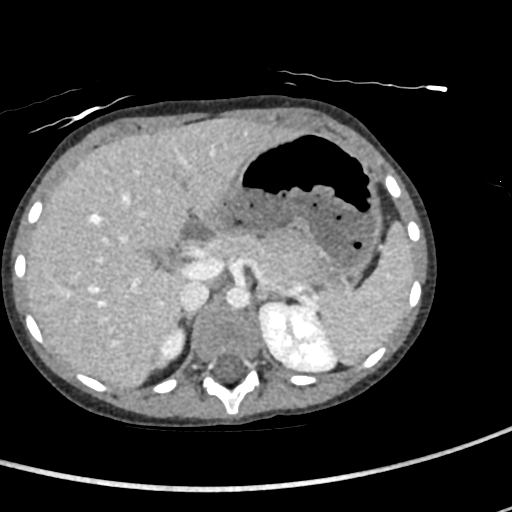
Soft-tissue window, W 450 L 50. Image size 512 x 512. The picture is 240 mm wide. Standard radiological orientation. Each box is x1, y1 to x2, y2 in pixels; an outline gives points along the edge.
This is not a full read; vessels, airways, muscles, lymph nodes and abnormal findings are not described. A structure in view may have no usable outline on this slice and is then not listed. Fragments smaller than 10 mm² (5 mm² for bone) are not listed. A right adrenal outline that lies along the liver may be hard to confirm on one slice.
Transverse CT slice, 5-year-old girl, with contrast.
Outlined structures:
Liver: outline [214, 120, 253, 122, 301, 131, 258, 151, 238, 179, 225, 190, 213, 215, 207, 220, 190, 217, 182, 226, 174, 247, 155, 246, 149, 250, 148, 258, 153, 266, 167, 274, 181, 275, 185, 284, 177, 291, 180, 317, 157, 346, 142, 382, 135, 387, 122, 388, 73, 367, 58, 357, 48, 344, 32, 311, 27, 289, 29, 247, 52, 195, 81, 160, 108, 142]
Gallbladder: x1=150 y1=248 x2=175 y2=269
Right kidney: outline [179, 327, 185, 331, 185, 342, 180, 354, 175, 360, 165, 367, 159, 369, 155, 368, 154, 357, 158, 352, 160, 345, 173, 330]
Duodenum: x1=179 y1=219 x2=214 y2=245
Right adrenal gland: x1=186 y1=317 x2=191 y2=326
Pancreas: outline [218, 234, 229, 237, 252, 236, 259, 248, 265, 252, 284, 253, 309, 247, 316, 258, 315, 272, 310, 278, 298, 284, 273, 283, 263, 276, 259, 264, 250, 257, 213, 257, 207, 246, 216, 240]; x1=318 y1=291 x2=343 y2=304
Stomach: outline [304, 133, 321, 134, 346, 148, 366, 168, 375, 187, 381, 222, 377, 248, 369, 264, 350, 277, 325, 277, 318, 267, 319, 258, 314, 244, 301, 229, 283, 228, 266, 236, 230, 235, 217, 232, 210, 222, 224, 196, 258, 154]
Spinal canal: x1=214 y1=354 x2=243 y2=383
Small intestine: x1=258 y1=229 x2=312 y2=251
Left kidney: outline [270, 301, 291, 305, 301, 304, 312, 309, 322, 323, 335, 352, 335, 365, 331, 369, 321, 372, 294, 370, 286, 367, 270, 353, 263, 340, 259, 320, 261, 306]
Spleen: outline [395, 220, 405, 229, 413, 261, 413, 279, 407, 304, 397, 325, 380, 345, 361, 360, 344, 364, 338, 359, 321, 308, 354, 293, 373, 273]
Skeleton: x1=14 y1=255 x2=25 y2=277; x1=26 y1=315 x2=42 y2=341; x1=28 y1=202 x2=41 y2=222; x1=77 y1=374 x2=105 y2=391; x1=154 y1=379 x2=176 y2=393; outline [252, 371, 255, 372, 258, 383, 251, 391, 247, 392, 244, 395, 239, 402, 236, 413, 228, 413, 223, 402, 217, 396, 208, 393, 207, 389, 203, 384, 204, 380, 207, 377, 210, 377, 215, 382, 230, 392, 232, 392, 236, 387, 243, 382, 248, 374]; x1=291 y1=375 x2=315 y2=385; x1=363 y1=347 x2=385 y2=367; x1=386 y1=175 x2=400 y2=197; x1=408 y1=222 x2=419 y2=241; x1=409 y1=281 x2=420 y2=306
Outer skin contour: outline [264, 94, 310, 98, 344, 110, 373, 134, 412, 182, 429, 219, 436, 258, 433, 299, 416, 339, 397, 364, 366, 390, 331, 407, 302, 415, 241, 425, 156, 430, 125, 425, 76, 405, 34, 366, 1, 308, 1, 239, 28, 187, 65, 135, 78, 124, 99, 114, 155, 102]